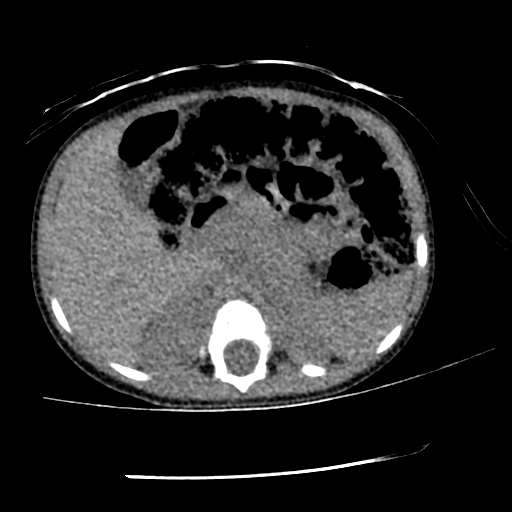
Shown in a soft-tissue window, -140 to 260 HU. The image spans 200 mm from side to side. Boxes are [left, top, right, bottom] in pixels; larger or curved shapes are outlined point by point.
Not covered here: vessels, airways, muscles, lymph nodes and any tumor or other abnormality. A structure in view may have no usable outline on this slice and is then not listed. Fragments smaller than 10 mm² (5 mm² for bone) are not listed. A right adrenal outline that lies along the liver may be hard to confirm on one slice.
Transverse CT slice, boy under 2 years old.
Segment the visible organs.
- Spinal canal: [224, 340, 258, 375]
- Liver: outline 113,129 118,129 119,135 113,148 110,171 120,199 162,249 201,266 199,272 140,331 133,362 127,365 98,354 74,330 58,298 52,256 56,203 64,175 90,142
- Gallbladder: outline 114,168 132,172 138,170 145,170 146,175 143,183 142,207 148,230 132,212 123,199 114,180
- Spleen: outline 392,279 408,279 412,282 409,299 397,320 369,355 352,360 339,358 324,344 314,327 312,303 320,297 357,294 376,282
- Stomach: [307, 258, 321, 279]
- Pancreas: outline 231,208 257,219 272,221 285,232 301,252 304,269 313,282 314,295 309,302 296,303 277,295 265,282 255,263 244,255 234,255 217,265 201,260 210,229
- Duodenum: outline 215,191 221,191 227,194 230,199 230,204 207,231 199,260 194,261 186,259 182,254 184,224 194,202 198,199 207,198
- Small intestine: outline 174,107 179,109 179,121 173,137 161,146 142,166 136,168 119,166 114,159 114,153 124,126 131,119 142,114; outline 285,161 329,168 349,199 355,230 327,257 306,256 276,221 237,207 227,191 214,188 227,170 251,162
- Large intestine: outline 223,95 257,95 316,105 346,114 361,123 386,150 405,192 415,238 413,273 406,277 376,279 353,293 336,293 328,289 325,284 328,263 332,255 355,235 357,213 344,184 329,166 301,159 255,159 224,169 207,194 192,201 180,229 177,250 165,247 152,230 145,208 145,191 152,163 162,148 175,138 182,118 192,105
- Right kidney: outline 172,312 185,312 199,319 202,325 202,341 197,357 189,367 179,371 167,373 148,371 137,360 140,335 155,318
- Left kidney: [271, 305, 330, 365]
- Skeleton: [52, 299, 70, 331]; [111, 363, 148, 380]; outline 234,300 244,301 258,311 265,325 264,332 270,342 266,354 264,376 255,380 245,391 241,391 233,384 222,381 215,376 216,367 208,349 218,311 226,303 with a hole 239,338 250,339 260,348 259,360 254,371 240,377 227,372 223,359 225,345 229,341; [302, 364, 324, 376]; [377, 326, 401, 352]; [417, 235, 427, 266]
- Outer skin contour: outline 248,78 291,78 350,94 378,110 397,129 417,163 429,200 433,224 433,281 425,308 401,350 374,375 336,397 275,409 170,411 137,401 99,383 60,348 50,333 36,300 30,267 34,204 44,173 60,145 77,126 97,112 131,96 174,84 223,83